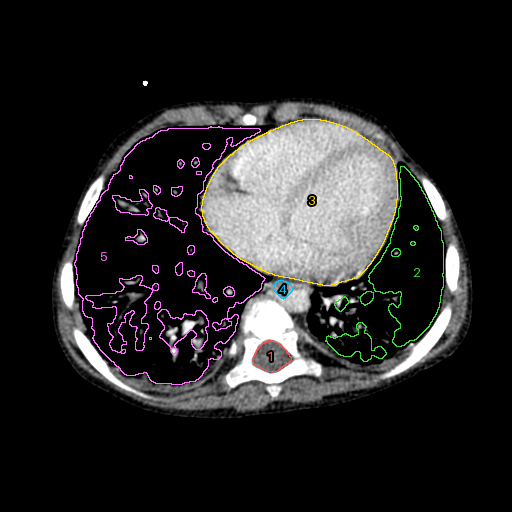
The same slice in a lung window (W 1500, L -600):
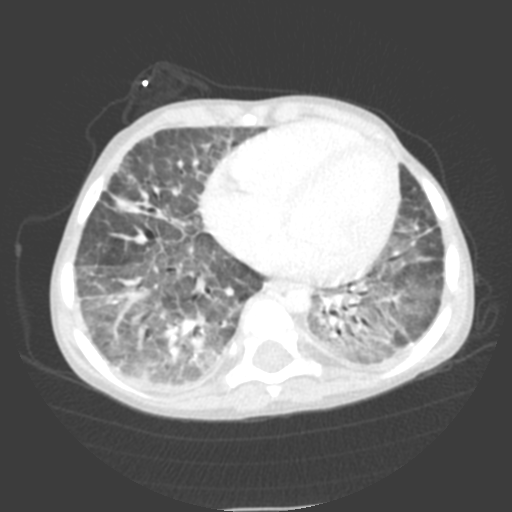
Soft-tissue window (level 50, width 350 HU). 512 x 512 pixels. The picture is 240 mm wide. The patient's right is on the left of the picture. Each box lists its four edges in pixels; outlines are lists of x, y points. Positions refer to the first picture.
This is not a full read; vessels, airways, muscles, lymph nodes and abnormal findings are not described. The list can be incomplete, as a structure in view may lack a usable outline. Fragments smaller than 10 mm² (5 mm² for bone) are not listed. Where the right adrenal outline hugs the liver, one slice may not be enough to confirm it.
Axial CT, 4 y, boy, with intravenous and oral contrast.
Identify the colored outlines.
1: spinal canal
2: left lung
3: heart
4: esophagus
5: right lung
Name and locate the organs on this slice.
Right lung: outline (210, 126) (260, 129) (233, 146) (230, 145) (231, 137) (226, 140) (224, 151) (213, 163) (203, 182) (203, 190) (197, 195) (195, 212) (201, 218) (204, 232) (210, 234) (226, 252) (265, 278) (258, 291) (228, 309) (228, 318) (238, 315) (235, 331) (225, 343) (220, 341) (214, 346) (221, 351) (221, 356) (209, 359) (207, 368) (198, 379) (182, 384) (155, 383) (145, 372) (124, 374) (94, 342) (92, 319) (82, 311) (83, 299) (78, 294) (74, 262) (90, 213) (134, 146) (160, 130) with a hole (140, 189) (148, 194) (152, 205) (146, 209) (146, 215) (121, 212) (116, 208) (113, 195) (140, 201) with a hole (157, 207) (166, 211) (166, 221) (153, 215) with a hole (170, 217) (187, 223) (183, 232) (169, 222) with a hole (138, 229) (146, 236) (146, 242) (138, 244) (125, 239) (134, 237) with a hole (202, 273) (206, 276) (204, 290) (209, 298) (192, 291) with a hole (137, 275) (142, 277) (139, 284) (152, 290) (144, 301) (146, 312) (141, 318) (141, 322) (148, 325) (144, 346) (141, 350) (135, 348) (137, 327) (129, 323) (134, 313) (131, 310) (125, 314) (125, 321) (118, 328) (126, 342) (118, 352) (109, 344) (113, 336) (107, 325) (113, 322) (116, 307) (96, 308) (85, 297) (121, 291) (124, 286) (119, 279) with a hole (162, 309) (172, 318) (180, 319) (185, 313) (194, 315) (200, 310) (208, 321) (205, 327) (207, 339) (203, 345) (199, 349) (192, 345) (191, 340) (196, 333) (189, 330) (174, 344) (176, 351) (173, 353) (159, 336) (164, 325) (157, 314) with a hole (225, 318) (231, 324) (216, 330) (212, 324) (220, 324)
Heart: outline (302, 119) (326, 120) (355, 131) (388, 154) (396, 171) (395, 212) (380, 249) (360, 275) (331, 285) (274, 275) (240, 259) (209, 230) (202, 216) (206, 187) (217, 167) (230, 154) (270, 130)
Spinal canal: left=252, top=340, right=291, bottom=372
Esophagus: left=273, top=280, right=292, bottom=299
Left lung: outline (358, 322) (362, 322) (366, 326) (364, 332) (367, 333) (371, 338) (371, 349) (373, 350) (375, 347) (381, 346) (385, 350) (386, 354) (382, 358) (378, 358) (372, 355) (371, 358) (367, 361) (363, 361) (360, 358) (360, 353) (358, 351) (356, 351) (351, 356) (343, 356) (338, 354) (325, 341) (326, 336) (328, 335) (334, 338) (344, 333) (351, 336) (357, 334) (358, 330) (356, 328) (356, 324); left=334, top=296, right=348, bottom=311; left=360, top=291, right=373, bottom=305; outline (400, 166) (404, 166) (418, 182) (441, 230) (443, 287) (439, 307) (429, 326) (416, 339) (396, 346) (392, 339) (400, 324) (390, 314) (388, 306) (393, 303) (397, 307) (401, 293) (375, 291) (368, 275) (390, 242) (398, 216)
Bones: left=61, top=263, right=73, bottom=306; outline (75, 330) (79, 331) (88, 340) (105, 363) (110, 373) (117, 380) (130, 389) (126, 389) (107, 378) (90, 362) (76, 341) (74, 335); left=78, top=178, right=101, bottom=222; outline (268, 300) (282, 307) (291, 320) (292, 326) (287, 327) (284, 331) (296, 333) (295, 349) (298, 356) (296, 357) (289, 352) (279, 341) (268, 338) (257, 345) (251, 357) (251, 364) (262, 371) (275, 373) (295, 360) (301, 359) (308, 367) (312, 363) (318, 365) (320, 372) (316, 374) (310, 368) (279, 382) (267, 383) (258, 379) (249, 379) (232, 387) (227, 382) (226, 376) (233, 368) (243, 362) (246, 352) (244, 341) (257, 337) (251, 330) (245, 331) (246, 317) (254, 304); left=243, top=115, right=255, bottom=124; left=268, top=386, right=279, bottom=396; outline (446, 309) (449, 309) (450, 311) (450, 317) (447, 325) (436, 342) (429, 350) (417, 361) (405, 369) (397, 373) (387, 375) (403, 363) (412, 354) (414, 348) (424, 338) (441, 313); left=423, top=180, right=445, bottom=219; left=446, top=246, right=459, bottom=290
Skin surface: outline (288, 97) (333, 100) (372, 115) (390, 130) (413, 163) (438, 189) (465, 246) (471, 272) (471, 318) (460, 344) (433, 366) (366, 397) (328, 407) (247, 417) (211, 419) (155, 413) (131, 405) (90, 383) (72, 366) (58, 341) (52, 316) (52, 283) (82, 193) (106, 150) (136, 123) (169, 106) (198, 101) (257, 102)